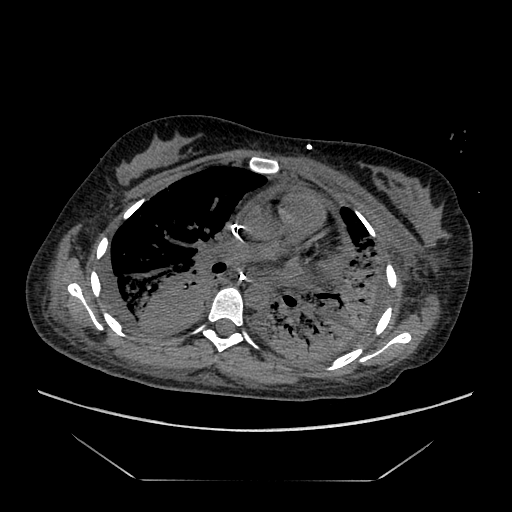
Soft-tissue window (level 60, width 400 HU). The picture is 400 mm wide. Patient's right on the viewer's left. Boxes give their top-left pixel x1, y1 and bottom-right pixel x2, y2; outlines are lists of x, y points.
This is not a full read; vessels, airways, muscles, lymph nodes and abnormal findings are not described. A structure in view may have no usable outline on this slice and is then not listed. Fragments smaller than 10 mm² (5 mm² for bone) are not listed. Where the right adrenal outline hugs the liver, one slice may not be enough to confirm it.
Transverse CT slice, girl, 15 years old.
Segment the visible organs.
| Structure | Location |
|---|---|
| Spinal canal | outline [222, 318, 228, 318, 233, 323, 234, 326, 233, 332, 227, 336, 220, 335, 215, 328, 216, 321] |
| Right lung | outline [212, 166, 244, 168, 264, 176, 266, 181, 239, 200, 221, 229, 213, 235, 190, 243, 177, 242, 195, 250, 187, 267, 174, 269, 166, 266, 133, 273, 120, 288, 110, 253, 112, 238, 119, 227, 158, 192] |
| Left lung | outline [343, 206, 350, 208, 367, 230, 374, 242, 373, 246, 370, 249, 358, 251, 351, 243, 344, 230, 344, 227, 339, 216, 339, 210] |
| Esophagus | outline [235, 268, 243, 268, 250, 273, 252, 279, 247, 286, 237, 286, 230, 280, 229, 274] |
| Right breast | outline [190, 115, 213, 117, 244, 126, 249, 130, 249, 140, 242, 148, 221, 150, 178, 163, 113, 194, 97, 186, 94, 172, 98, 162, 124, 135, 147, 122] |
| Left breast | outline [346, 144, 380, 148, 413, 158, 437, 170, 452, 188, 458, 209, 469, 227, 471, 255, 456, 262, 429, 252, 378, 197, 338, 167, 337, 152] |
| Bones | outline [70, 284, 76, 284, 81, 289, 81, 293, 87, 306, 93, 314, 96, 321, 101, 326, 100, 329, 96, 326, 92, 318, 86, 311, 86, 307, 81, 300, 69, 292, 68, 287]; x1=91 y1=273 x2=99 y2=294; x1=97 y1=238 x2=107 y2=257; outline [106, 314, 111, 316, 119, 324, 121, 328, 121, 335, 116, 333, 110, 327, 104, 316]; x1=124 y1=201 x2=141 y2=217; outline [205, 330, 212, 330, 219, 338, 223, 339, 226, 339, 233, 334, 240, 334, 242, 336, 242, 339, 220, 351, 215, 344, 204, 334]; outline [227, 288, 233, 288, 239, 293, 241, 297, 241, 322, 239, 325, 237, 325, 227, 317, 221, 317, 214, 321, 212, 321, 209, 318, 214, 299, 220, 291]; x1=245 y1=336 x2=250 y2=342; outline [253, 158, 271, 160, 277, 164, 277, 169, 272, 172, 257, 171, 250, 166, 250, 162]; outline [354, 350, 360, 350, 361, 352, 355, 359, 341, 367, 331, 369, 332, 365, 338, 358]; outline [359, 213, 373, 229, 373, 234, 368, 230, 358, 216]; outline [405, 332, 410, 336, 409, 341, 406, 343, 392, 343, 370, 358, 364, 361, 361, 360, 361, 358, 369, 355, 376, 348, 385, 343, 388, 343, 396, 336]; outline [388, 309, 391, 310, 389, 321, 384, 329, 380, 333, 378, 333, 376, 331, 378, 322, 385, 311]; x1=386 y1=266 x2=396 y2=286 |
| Skin surface | outline [187, 114, 221, 118, 279, 136, 377, 146, 437, 170, 457, 197, 469, 225, 472, 246, 467, 290, 453, 328, 439, 352, 426, 363, 405, 371, 391, 384, 365, 397, 279, 401, 151, 387, 79, 363, 49, 345, 38, 334, 30, 318, 26, 279, 30, 265, 52, 226, 78, 187, 119, 138, 152, 120] |